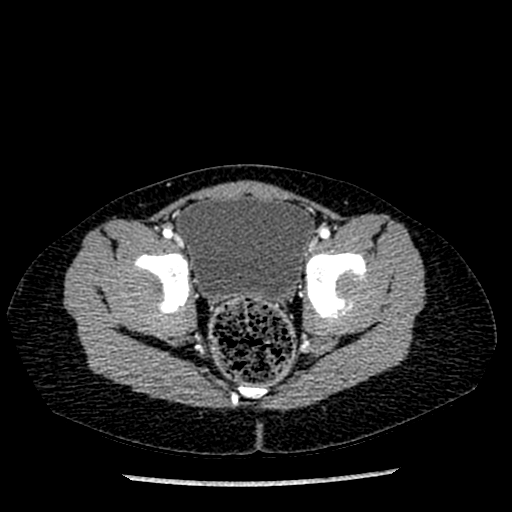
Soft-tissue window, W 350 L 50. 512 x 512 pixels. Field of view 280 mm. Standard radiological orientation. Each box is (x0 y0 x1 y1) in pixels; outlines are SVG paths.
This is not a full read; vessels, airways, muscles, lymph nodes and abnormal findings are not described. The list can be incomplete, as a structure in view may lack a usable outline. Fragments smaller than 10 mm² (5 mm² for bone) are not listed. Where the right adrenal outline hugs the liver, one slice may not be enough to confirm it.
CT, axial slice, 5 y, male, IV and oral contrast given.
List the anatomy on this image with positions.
- Urinary bladder: outline M219 198L276 200L297 206L311 216L313 231L296 285L287 297L269 300L238 294L210 299L201 292L177 227V218L183 209L194 203Z
- Rectum: outline M234 297L255 298L276 306L293 328V363L286 376L271 387L234 381L220 369L211 353L208 335L210 318L221 303Z
- Bones: outline M145 254L148 256L179 254L187 264L186 276L188 295L183 305H179L172 312H164L161 309L162 303L165 300L164 285L161 278L149 269L139 266L136 263L138 259Z; (232 394 237 403); (239 386 266 396); outline M342 253H352L360 256L363 260L365 270L363 272L354 271L350 267L337 276L334 282V295L344 302V306L328 316L322 317L312 305L308 295V275L306 268L308 262L316 255H335Z
- Skin surface: outline M225 164L284 166L350 182L383 198L443 237L460 254L481 284L495 321L493 349L471 390L444 407L371 439L304 455L260 453L238 457H199L168 453L109 437L56 413L28 372L10 324V300L26 269L53 241L119 196L184 172Z